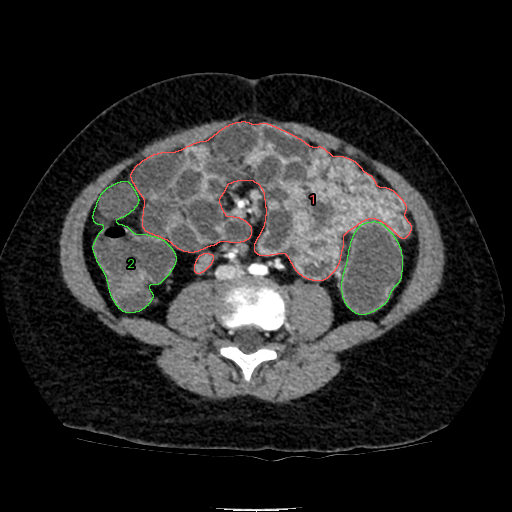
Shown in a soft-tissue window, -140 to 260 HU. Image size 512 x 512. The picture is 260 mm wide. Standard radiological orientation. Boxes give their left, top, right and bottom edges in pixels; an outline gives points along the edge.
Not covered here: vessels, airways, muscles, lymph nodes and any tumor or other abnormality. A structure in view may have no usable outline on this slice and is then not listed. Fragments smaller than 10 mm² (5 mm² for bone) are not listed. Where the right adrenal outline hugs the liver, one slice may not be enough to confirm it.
Transverse CT slice, 4 y, boy, contrast-enhanced.
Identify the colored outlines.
1: small bowel
2: large bowel
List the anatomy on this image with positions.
| Structure | Location |
|---|---|
| Large bowel | outline (120, 181) (128, 181) (139, 200) (133, 210) (116, 221) (136, 234) (164, 240) (176, 256) (169, 274) (160, 283) (149, 286) (153, 294) (151, 301) (135, 312) (122, 311) (115, 304) (92, 249) (103, 228) (92, 218) (96, 202) (107, 187); outline (372, 221) (383, 224) (397, 240) (402, 255) (401, 278) (383, 305) (369, 313) (358, 314) (344, 302) (341, 281) (354, 232) (361, 224) |
| Small bowel | outline (241, 121) (270, 124) (310, 146) (320, 146) (333, 156) (355, 161) (378, 186) (393, 190) (403, 200) (406, 205) (404, 215) (411, 225) (409, 234) (401, 238) (381, 221) (366, 219) (343, 236) (340, 260) (335, 270) (323, 280) (308, 279) (295, 270) (284, 253) (259, 255) (254, 251) (254, 243) (264, 225) (266, 208) (264, 193) (252, 180) (229, 183) (219, 199) (227, 216) (239, 217) (251, 226) (251, 235) (244, 241) (220, 241) (188, 252) (145, 231) (142, 227) (144, 200) (130, 177) (134, 167) (153, 154) (174, 152) (205, 141) (225, 126); left=194, top=253, right=213, bottom=273 |
| Bone | outline (230, 346) (236, 347) (244, 354) (252, 354) (260, 349) (269, 349) (273, 350) (276, 353) (276, 357) (273, 359) (264, 360) (260, 362) (253, 369) (249, 379) (247, 380) (244, 376) (241, 367) (231, 358) (221, 354) (220, 350) (223, 347); left=222, top=289, right=284, bottom=329 |
| Body surface (skin) | outline (198, 72) (242, 76) (311, 74) (354, 86) (383, 101) (408, 120) (453, 176) (493, 260) (503, 297) (503, 316) (489, 358) (474, 387) (452, 418) (431, 435) (400, 448) (362, 449) (336, 454) (163, 448) (76, 429) (65, 423) (42, 395) (22, 358) (1, 300) (1, 242) (51, 163) (92, 119) (121, 98) (149, 84) |